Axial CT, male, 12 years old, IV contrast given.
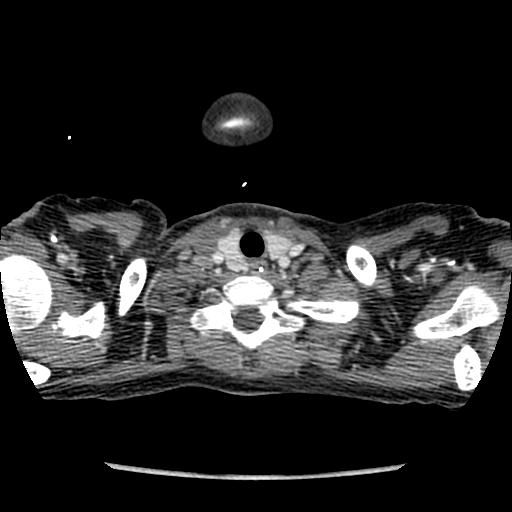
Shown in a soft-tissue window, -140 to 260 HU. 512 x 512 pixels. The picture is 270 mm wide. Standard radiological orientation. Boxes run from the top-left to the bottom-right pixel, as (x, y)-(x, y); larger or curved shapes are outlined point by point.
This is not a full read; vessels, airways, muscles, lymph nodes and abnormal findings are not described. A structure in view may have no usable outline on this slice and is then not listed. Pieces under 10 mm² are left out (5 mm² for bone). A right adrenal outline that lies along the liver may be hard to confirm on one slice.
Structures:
| Structure | Location |
|---|---|
| Spinal canal | (236, 309)-(261, 328) |
| Esophagus | (249, 259)-(268, 275) |
| Skeleton | outline (12, 255) (23, 256) (35, 262) (47, 276) (51, 288) (50, 304) (43, 319) (33, 327) (17, 329) (13, 332) (6, 312) (7, 304) (1, 271) (1, 261); (25, 361)-(50, 383); outline (99, 302) (102, 303) (104, 308) (104, 325) (101, 329) (100, 334) (97, 337) (91, 337) (89, 335) (81, 334) (75, 336) (64, 335) (62, 334) (62, 327) (58, 326) (55, 329) (52, 327) (53, 324) (56, 325) (58, 323) (59, 318) (63, 312) (66, 312) (73, 317) (81, 316); (119, 259)-(146, 315); outline (241, 276) (256, 276) (266, 281) (272, 289) (266, 299) (260, 300) (261, 303) (233, 306) (230, 315) (235, 329) (245, 334) (257, 330) (265, 319) (259, 306) (272, 299) (277, 302) (278, 308) (283, 313) (301, 318) (303, 327) (293, 333) (274, 334) (252, 348) (239, 341) (230, 331) (194, 327) (191, 318) (199, 310) (219, 304) (223, 300) (231, 303) (225, 293) (228, 290) (224, 289) (224, 286); (225, 120)-(241, 126); (288, 300)-(358, 322); (347, 246)-(376, 285); outline (471, 286) (482, 290) (494, 302) (499, 313) (495, 320) (486, 325) (473, 327) (461, 335) (454, 335) (448, 338) (431, 339) (417, 336) (414, 328) (419, 323) (445, 313) (452, 307) (459, 295); (453, 345)-(480, 389) |
| Outer skin contour | outline (53, 195) (144, 200) (177, 219) (236, 202) (268, 204) (331, 220) (347, 220) (414, 202) (460, 204) (510, 224) (510, 301) (479, 380) (465, 401) (454, 408) (384, 404) (309, 393) (237, 395) (197, 387) (113, 401) (55, 400) (37, 388) (24, 365) (1, 302) (0, 282) (1, 226); outline (232, 93) (244, 93) (253, 96) (267, 108) (271, 116) (271, 128) (261, 140) (250, 145) (226, 146) (212, 141) (204, 133) (202, 123) (208, 108) (219, 98) |